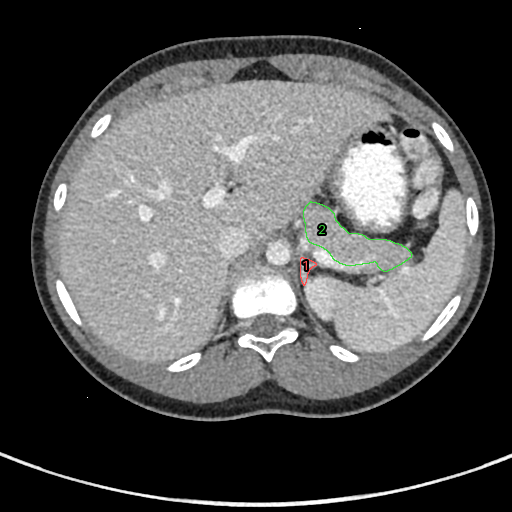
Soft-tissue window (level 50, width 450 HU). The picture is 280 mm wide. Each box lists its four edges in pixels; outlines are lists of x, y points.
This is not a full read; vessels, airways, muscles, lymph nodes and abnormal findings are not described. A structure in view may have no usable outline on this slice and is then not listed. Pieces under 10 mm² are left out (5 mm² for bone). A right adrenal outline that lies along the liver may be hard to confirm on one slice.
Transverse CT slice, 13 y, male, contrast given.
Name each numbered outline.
1: left adrenal gland
2: pancreas
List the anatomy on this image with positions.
The spinal canal is at left=251, top=312, right=280, bottom=337. Liver: outline (246, 80) (295, 81) (343, 88) (375, 100) (392, 117) (356, 127) (339, 146) (320, 180) (289, 221) (229, 265) (215, 320) (199, 346) (160, 362) (128, 357) (108, 345) (90, 327) (72, 299) (60, 271) (60, 229) (74, 172) (96, 140) (132, 112) (205, 86); 161.5 cm². Spleen: outline (450, 187) (456, 188) (463, 198) (466, 228) (465, 256) (453, 296) (422, 331) (402, 346) (380, 354) (348, 349) (338, 338) (334, 323) (336, 303) (344, 285) (377, 286) (421, 262) (438, 226) (442, 199); 30.1 cm². The stomach is at outline (370, 125) (385, 128) (396, 139) (408, 176) (409, 198) (405, 216) (395, 229) (385, 233) (368, 233) (354, 226) (337, 204) (327, 178) (338, 153) (351, 135); 20.2 cm². The pancreas is at outline (310, 201) (328, 207) (334, 213) (339, 224) (349, 233) (358, 233) (369, 239) (386, 239) (401, 244) (411, 252) (411, 257) (387, 271) (381, 270) (374, 261) (355, 265) (339, 263) (325, 249) (309, 242) (306, 237) (303, 210); 10.5 cm². Large intestine at outline (406, 126) (416, 126) (423, 130) (437, 150) (444, 168) (438, 208) (435, 212) (420, 220) (414, 219) (411, 215) (412, 203) (419, 190) (411, 186) (413, 165) (404, 152) (399, 139) (400, 130); 8.1 cm². Left adrenal gland: left=300, top=257, right=316, bottom=285. Left kidney: left=304, top=275, right=343, bottom=320; 3.7 cm². Bones at left=54, top=184, right=66, bottom=209; outline (57, 281) (60, 281) (67, 291) (75, 307) (80, 323) (74, 321) (66, 311) (56, 289); left=91, top=115, right=110, bottom=137; outline (193, 353) (198, 353) (200, 356) (194, 365) (181, 371) (171, 371) (169, 369) (169, 367) (173, 363); left=232, top=276, right=295, bottom=317; outline (287, 329) (294, 330) (297, 333) (296, 338) (289, 343) (284, 343) (279, 346) (275, 350) (269, 361) (253, 348) (243, 347) (238, 343) (238, 340) (246, 334) (251, 334) (258, 338) (271, 338) (276, 336) (283, 330); left=330, top=346, right=357, bottom=361; outline (456, 296) (459, 297) (459, 303) (451, 317) (436, 333) (427, 339) (424, 339) (423, 337) (425, 333) (436, 320) (443, 309); left=432, top=123, right=453, bottom=150; left=466, top=198, right=478, bottom=234. Skin surface: outline (250, 34) (328, 36) (358, 44) (390, 60) (426, 90) (451, 117) (469, 143) (487, 183) (493, 208) (495, 245) (489, 282) (473, 320) (449, 354) (430, 373) (394, 399) (360, 413) (341, 417) (271, 413) (225, 421) (196, 421) (151, 411) (105, 387) (74, 358) (50, 324) (38, 297) (30, 257) (36, 200) (54, 155) (88, 105) (125, 68) (153, 52) (190, 40).